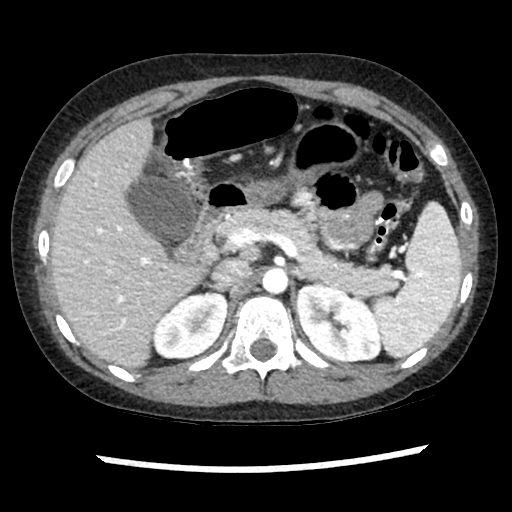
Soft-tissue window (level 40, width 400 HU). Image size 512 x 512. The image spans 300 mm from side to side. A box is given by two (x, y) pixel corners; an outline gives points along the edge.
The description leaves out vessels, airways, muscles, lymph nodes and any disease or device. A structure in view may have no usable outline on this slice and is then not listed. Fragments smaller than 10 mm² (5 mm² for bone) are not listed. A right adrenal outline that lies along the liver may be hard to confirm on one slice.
CT, axial slice, 10-year-old boy, with intravenous contrast.
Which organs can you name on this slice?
Liver, gallbladder, right kidney, large intestine, duodenum, stomach, pancreas, spinal canal, small intestine, left adrenal gland, left kidney and spleen.
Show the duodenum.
Outline (202, 207) (204, 207) (212, 214) (222, 216) (209, 230) (203, 241) (202, 252) (207, 258) (208, 262) (206, 265) (200, 266) (178, 261) (173, 258) (172, 249) (185, 240) (190, 234) (198, 219).
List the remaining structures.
- Liver: outline (144, 116) (148, 116) (152, 124) (151, 145) (141, 173) (123, 189) (124, 207) (135, 224) (163, 247) (172, 262) (209, 271) (156, 319) (149, 335) (149, 361) (138, 369) (109, 361) (80, 341) (56, 295) (51, 245) (58, 205) (85, 155) (112, 130)
- Gallbladder: outline (143, 176) (173, 180) (187, 187) (193, 194) (197, 205) (197, 215) (183, 238) (170, 242) (160, 240) (147, 232) (130, 214) (124, 198) (126, 188) (133, 180)
- Right kidney: outline (214, 291) (221, 293) (227, 304) (225, 320) (216, 340) (203, 352) (192, 357) (167, 358) (160, 355) (153, 344) (154, 329) (160, 318) (184, 298) (192, 294)
- Large intestine: outline (251, 85) (270, 85) (295, 92) (299, 118) (284, 135) (203, 161) (201, 164) (210, 183) (199, 202) (188, 185) (157, 167) (154, 148) (160, 124) (166, 116) (202, 98); outline (315, 104) (327, 104) (358, 112) (386, 134) (407, 138) (423, 163) (424, 177) (415, 185) (419, 189) (420, 197) (415, 197) (409, 211) (402, 215) (374, 265) (367, 263) (363, 256) (374, 236) (380, 210) (389, 196) (407, 198) (411, 193) (411, 185) (399, 181) (385, 161) (350, 127) (336, 120) (311, 118) (309, 111)
- Stomach: outline (322, 122) (341, 124) (359, 138) (361, 153) (356, 160) (339, 167) (319, 170) (292, 192) (269, 205) (225, 214) (215, 213) (204, 205) (208, 188) (220, 181) (232, 179) (248, 183) (254, 179) (285, 174) (301, 133) (309, 126)
- Pancreas: outline (281, 207) (295, 212) (307, 226) (314, 242) (339, 258) (372, 268) (388, 262) (391, 265) (389, 273) (399, 281) (397, 289) (380, 295) (359, 296) (332, 285) (307, 272) (298, 263) (295, 242) (276, 229) (265, 232) (246, 227) (231, 229) (227, 233) (233, 246) (230, 253) (223, 254) (215, 261) (205, 254) (203, 245) (207, 235) (223, 219) (245, 210) (274, 210)
- Spinal canal: (250, 338)-(277, 360)
- Small intestine: outline (324, 170) (343, 170) (353, 178) (361, 193) (376, 189) (384, 196) (374, 220) (371, 237) (351, 253) (340, 253) (317, 243) (307, 223) (288, 203) (288, 198) (295, 191)
- Left adrenal gland: (290, 264)-(318, 282)
- Left kidney: outline (308, 284) (337, 288) (350, 298) (359, 298) (366, 304) (377, 326) (381, 344) (375, 357) (363, 361) (341, 361) (323, 354) (311, 343) (300, 325) (296, 306) (298, 291)
- Spleen: outline (430, 201) (443, 207) (455, 234) (461, 260) (459, 288) (437, 332) (416, 350) (394, 357) (384, 347) (373, 305) (386, 296) (396, 296) (407, 279) (406, 251) (421, 213)
- Bones: (38, 231)-(49, 256); (55, 160)-(73, 186); (56, 315)-(75, 342); (108, 365)-(133, 381); outline (225, 342) (227, 343) (225, 349) (208, 368) (201, 370) (190, 369) (190, 366) (192, 364) (217, 352) (224, 345); outline (259, 297) (277, 300) (285, 309) (291, 323) (293, 356) (299, 362) (295, 365) (290, 364) (284, 370) (269, 369) (262, 378) (254, 368) (229, 372) (222, 364) (232, 352) (232, 342) (236, 335) (237, 321) (240, 317) (238, 314) (241, 308) (249, 300) with a hole (259, 336) (269, 338) (278, 347) (276, 354) (264, 362) (258, 361) (249, 352) (250, 344); outline (297, 340) (299, 340) (308, 349) (323, 360) (327, 365) (325, 367) (317, 367) (307, 361) (296, 349); (402, 348)-(426, 367); (430, 145)-(446, 165); (460, 202)-(472, 223); (460, 274)-(471, 301)
- Skin surface: outline (189, 52) (318, 52) (370, 60) (412, 81) (450, 119) (474, 155) (491, 194) (497, 225) (497, 266) (483, 319) (463, 356) (443, 379) (393, 405) (348, 419) (227, 425) (176, 421) (112, 409) (75, 388) (46, 358) (22, 313) (12, 270) (12, 208) (26, 163) (53, 118) (89, 83) (132, 62)